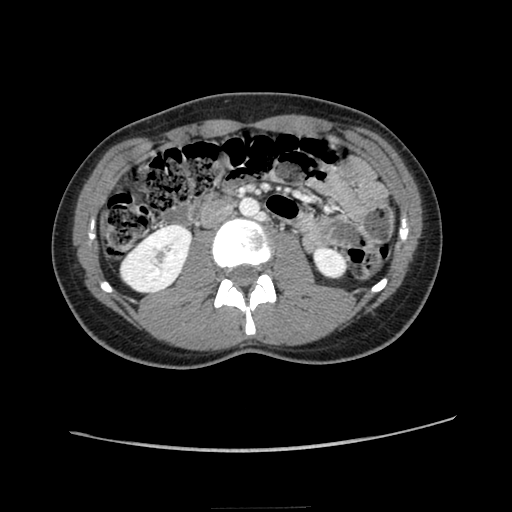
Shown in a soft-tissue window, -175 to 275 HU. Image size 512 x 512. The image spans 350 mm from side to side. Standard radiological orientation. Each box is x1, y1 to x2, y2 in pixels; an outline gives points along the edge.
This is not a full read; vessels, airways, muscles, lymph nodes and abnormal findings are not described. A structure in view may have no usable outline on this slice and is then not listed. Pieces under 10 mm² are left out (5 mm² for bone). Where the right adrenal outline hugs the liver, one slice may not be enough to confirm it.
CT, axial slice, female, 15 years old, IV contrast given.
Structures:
Duodenum: x1=221 y1=196 x2=237 y2=206. Small intestine: outline [212, 191, 217, 192, 218, 196, 208, 201, 203, 206, 199, 217, 193, 223, 189, 225, 184, 225, 176, 222, 167, 223, 163, 220, 162, 216, 165, 213]; outline [255, 133, 269, 134, 280, 153, 299, 151, 319, 160, 335, 148, 343, 159, 357, 156, 365, 160, 376, 171, 388, 193, 387, 201, 393, 212, 390, 238, 370, 246, 319, 245, 308, 253, 301, 233, 270, 212, 265, 206, 265, 199, 272, 193, 284, 194, 323, 216, 341, 215, 344, 211, 338, 203, 311, 187, 271, 180, 252, 181, 238, 185, 232, 195, 225, 193, 222, 190, 223, 180, 227, 173, 248, 161]. Large intestine: outline [234, 135, 251, 137, 249, 153, 242, 164, 227, 170, 213, 189, 163, 212, 153, 228, 124, 254, 118, 257, 106, 254, 102, 244, 104, 207, 114, 192, 129, 188, 126, 176, 131, 169, 171, 146, 198, 139, 218, 141]; x1=274 y1=132 x2=330 y2=157; x1=340 y1=146 x2=349 y2=157; x1=346 y1=244 x2=390 y2=278. Right kidney: outline [170, 225, 183, 226, 191, 234, 189, 249, 178, 274, 170, 284, 157, 291, 141, 292, 133, 289, 120, 276, 119, 270, 123, 259, 151, 233]. The left kidney is at x1=313 y1=247 x2=346 y2=277. The bones are at x1=101 y1=282 x2=111 y2=291; x1=212 y1=219 x2=270 y2=268; outline [263, 274, 266, 274, 271, 279, 275, 292, 275, 300, 273, 302, 258, 304, 253, 310, 251, 309, 249, 311, 255, 326, 255, 332, 253, 334, 247, 334, 245, 331, 245, 312, 235, 306, 228, 306, 224, 304, 216, 307, 214, 305, 214, 301, 222, 280, 228, 279, 232, 283, 232, 286, 241, 293, 245, 304, 248, 306, 250, 294, 257, 284, 257, 279]; x1=372 y1=279 x2=386 y2=291; x1=400 y1=219 x2=407 y2=239. Skin surface at outline [228, 92, 300, 94, 359, 110, 388, 128, 422, 167, 435, 193, 441, 218, 439, 266, 420, 311, 410, 325, 385, 347, 337, 363, 299, 363, 261, 353, 244, 353, 203, 367, 170, 369, 138, 363, 106, 349, 83, 329, 72, 313, 54, 272, 52, 231, 62, 196, 79, 166, 105, 138, 123, 126, 190, 100].